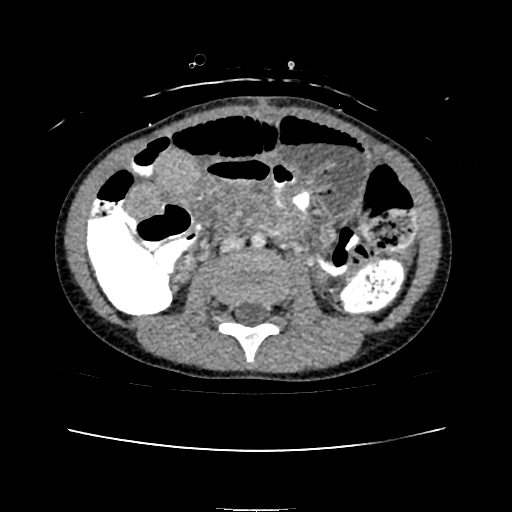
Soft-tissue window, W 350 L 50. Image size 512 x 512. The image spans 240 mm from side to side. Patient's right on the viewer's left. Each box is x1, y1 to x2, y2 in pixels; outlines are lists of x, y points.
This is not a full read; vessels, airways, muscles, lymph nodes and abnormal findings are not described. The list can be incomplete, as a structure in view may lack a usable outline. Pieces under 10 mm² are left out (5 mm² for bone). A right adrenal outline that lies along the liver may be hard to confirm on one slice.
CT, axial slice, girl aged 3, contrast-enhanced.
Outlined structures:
Small intestine at outline [286, 113, 341, 128, 367, 146, 370, 163, 353, 214, 336, 221, 308, 189, 303, 189, 294, 193, 290, 201, 311, 220, 311, 231, 306, 241, 281, 239, 256, 230, 222, 238, 204, 232, 195, 244, 192, 276, 187, 281, 174, 278, 140, 241, 137, 221, 124, 207, 136, 183, 130, 164, 134, 152, 155, 136, 214, 116, 251, 114, 270, 117]; x1=313 y1=266 x2=328 y2=287; outline [359, 243, 363, 243, 373, 251, 375, 253, 375, 256, 357, 269, 347, 280, 344, 281, 341, 278, 350, 268, 353, 259, 354, 249]. Large intestine at outline [121, 168, 129, 169, 134, 175, 133, 186, 122, 208, 135, 221, 136, 239, 169, 276, 171, 302, 157, 313, 132, 314, 116, 308, 101, 289, 88, 254, 86, 234, 92, 202, 107, 177]; x1=292 y1=191 x2=309 y2=211; outline [381, 162, 391, 164, 411, 191, 417, 218, 415, 241, 406, 249, 379, 252, 372, 249, 360, 235, 359, 241, 351, 250, 346, 270, 340, 275, 330, 276, 319, 266, 317, 254, 326, 256, 331, 251, 341, 226, 348, 225, 360, 232, 358, 207, 364, 185, 371, 168]; outline [380, 258, 395, 260, 404, 268, 404, 280, 396, 296, 388, 304, 376, 311, 350, 313, 344, 310, 339, 300, 341, 290, 364, 266]. The skeleton is at outline [223, 323, 235, 323, 251, 328, 260, 324, 272, 324, 278, 329, 278, 331, 277, 333, 266, 336, 260, 342, 253, 355, 253, 359, 249, 361, 239, 340, 233, 335, 226, 334, 220, 331, 219, 327]. Outer skin contour at outline [263, 94, 308, 98, 340, 109, 396, 141, 423, 166, 439, 192, 451, 236, 449, 274, 435, 311, 408, 343, 389, 356, 353, 373, 315, 382, 201, 379, 148, 365, 118, 351, 84, 324, 60, 283, 55, 261, 55, 232, 70, 188, 98, 154, 129, 134, 204, 102].